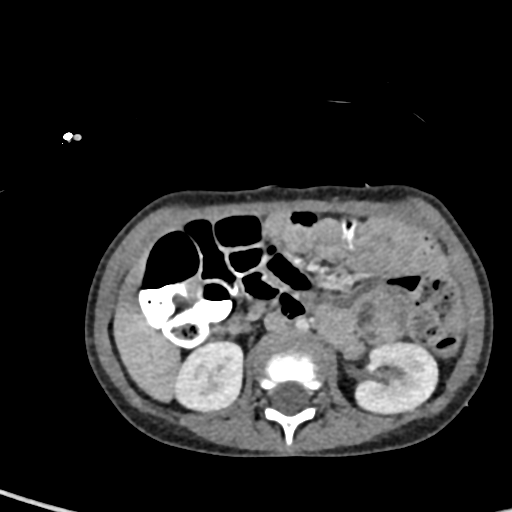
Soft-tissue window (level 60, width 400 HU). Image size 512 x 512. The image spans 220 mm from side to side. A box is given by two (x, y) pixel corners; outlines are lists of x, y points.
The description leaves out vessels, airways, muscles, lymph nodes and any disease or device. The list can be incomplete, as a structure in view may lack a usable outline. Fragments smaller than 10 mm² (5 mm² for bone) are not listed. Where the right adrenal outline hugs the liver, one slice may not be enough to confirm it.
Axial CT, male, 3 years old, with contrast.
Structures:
[{"structure": "liver", "location": ["outline (142, 256) (143, 264) (135, 286) (137, 307) (148, 325) (173, 344) (179, 353) (169, 401) (157, 399) (138, 386) (124, 366) (114, 338) (114, 313) (118, 294) (126, 277)"]},
{"structure": "large intestine", "location": ["outline (196, 217) (210, 219) (215, 241) (224, 251) (228, 267) (237, 276) (252, 329) (185, 349) (157, 332) (147, 321) (138, 305) (137, 287) (154, 240)", "outline (435, 274) (445, 274) (452, 278) (459, 287) (462, 300) (464, 323) (461, 342) (457, 353) (448, 358) (439, 357) (416, 342) (407, 327) (408, 313) (418, 288) (425, 279)"]},
{"structure": "right kidney", "location": ["outline (215, 341) (233, 342) (241, 348) (243, 359) (239, 393) (231, 404) (222, 409) (199, 411) (185, 407) (174, 394) (180, 368) (193, 350)"]},
{"structure": "small intestine", "location": ["outline (286, 210) (314, 210) (321, 217) (345, 214) (361, 220) (388, 217) (412, 222) (426, 228) (437, 239) (445, 254) (449, 273) (431, 273) (419, 283) (409, 303) (405, 317) (407, 335) (403, 339) (368, 344) (361, 359) (345, 359) (340, 351) (317, 335) (313, 315) (287, 322) (267, 303) (248, 302) (237, 273) (228, 263) (226, 251) (216, 239) (214, 221) (218, 216) (254, 212) (263, 221) (270, 212)"]},
{"structure": "spinal canal", "location": ["(273, 384)-(307, 413)"]},
{"structure": "left kidney", "location": ["outline (392, 342) (408, 342) (428, 351) (437, 365) (437, 382) (430, 396) (412, 409) (389, 414) (368, 411) (356, 402) (355, 388) (367, 380) (390, 382) (403, 374) (401, 368) (390, 364) (374, 363) (368, 356) (372, 348)"]},
{"structure": "skeleton", "location": ["(261, 355)-(319, 389)", "outline (267, 408) (274, 409) (285, 416) (294, 416) (305, 409) (313, 408) (314, 414) (311, 418) (300, 422) (295, 427) (291, 437) (291, 442) (288, 444) (286, 441) (286, 434) (283, 426) (278, 421) (274, 419) (268, 419) (266, 417) (265, 410)"]},
{"structure": "outer skin contour", "location": ["outline (372, 184) (412, 186) (438, 199) (466, 234) (487, 275) (493, 310) (489, 360) (477, 389) (449, 423) (417, 443) (378, 453) (345, 457) (230, 457) (168, 445) (145, 434) (121, 414) (91, 367) (85, 344) (85, 312) (97, 266) (112, 240) (131, 218) (154, 200) (184, 190)"]}]